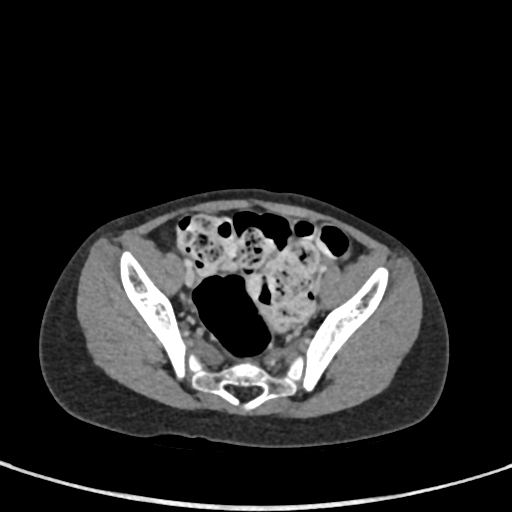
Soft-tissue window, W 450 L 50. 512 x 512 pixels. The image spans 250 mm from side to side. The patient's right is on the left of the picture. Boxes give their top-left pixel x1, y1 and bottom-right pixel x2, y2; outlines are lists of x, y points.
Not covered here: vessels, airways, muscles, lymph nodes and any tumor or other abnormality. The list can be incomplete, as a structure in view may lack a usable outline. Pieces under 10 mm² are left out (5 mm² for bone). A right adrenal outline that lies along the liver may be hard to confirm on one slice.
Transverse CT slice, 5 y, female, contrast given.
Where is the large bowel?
Outline [237, 209, 264, 210, 296, 219, 327, 222, 339, 226, 351, 238, 349, 258, 341, 260, 324, 254, 317, 258, 317, 307, 306, 320, 287, 332, 273, 328, 242, 272, 230, 270, 200, 275, 177, 246, 176, 225, 183, 214, 228, 215].
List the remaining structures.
- Rectum: outline [230, 272, 243, 275, 253, 300, 272, 331, 270, 349, 252, 360, 237, 361, 228, 356, 199, 320, 190, 298, 192, 288, 200, 279, 211, 274]
- Bone: outline [126, 252, 135, 259, 171, 305, 185, 347, 184, 369, 181, 376, 176, 372, 165, 347, 125, 291, 120, 262]; outline [379, 268, 387, 272, 387, 282, 379, 303, 341, 345, 310, 389, 304, 386, 300, 377, 291, 395, 248, 408, 247, 404, 264, 392, 262, 385, 225, 384, 224, 390, 236, 400, 235, 403, 215, 391, 200, 392, 192, 386, 191, 358, 211, 372, 249, 364, 272, 376, 287, 376, 297, 360, 306, 362, 310, 343, 328, 315, 354, 296]
- Body surface (skin): outline [231, 188, 289, 192, 316, 198, 382, 229, 417, 258, 441, 304, 449, 342, 445, 382, 437, 402, 425, 417, 399, 431, 358, 441, 315, 447, 262, 448, 184, 437, 115, 434, 84, 423, 57, 402, 40, 366, 40, 327, 50, 294, 81, 244, 98, 228, 126, 214, 201, 192]